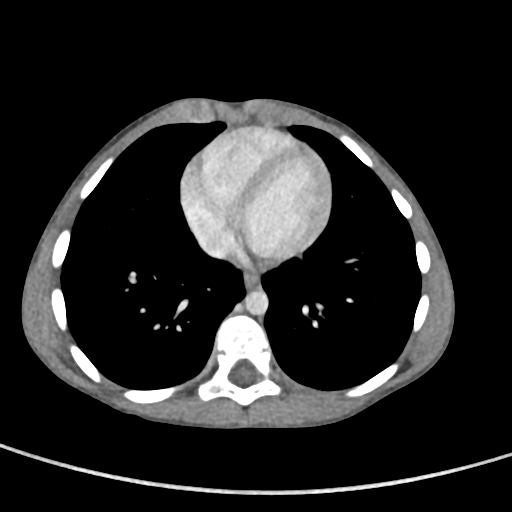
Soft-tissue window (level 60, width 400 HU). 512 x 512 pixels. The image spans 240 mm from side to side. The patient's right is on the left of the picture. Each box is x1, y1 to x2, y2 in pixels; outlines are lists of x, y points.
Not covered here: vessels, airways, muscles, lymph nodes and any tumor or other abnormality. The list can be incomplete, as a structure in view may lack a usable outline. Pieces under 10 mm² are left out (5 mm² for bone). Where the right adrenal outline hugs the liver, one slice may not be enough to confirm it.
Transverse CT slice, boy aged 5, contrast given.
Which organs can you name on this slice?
Spinal canal, right lung, left lung, heart and esophagus.
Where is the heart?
Outline [245, 126, 273, 128, 294, 137, 317, 155, 330, 180, 327, 220, 315, 239, 299, 253, 256, 271, 242, 269, 228, 259, 207, 253, 187, 221, 180, 197, 182, 175, 190, 161, 216, 137].
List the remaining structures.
Spinal canal: x1=229 y1=359 x2=258 y2=388
Right lung: outline [215, 122, 221, 123, 223, 128, 195, 151, 181, 170, 175, 184, 177, 202, 187, 231, 199, 250, 212, 260, 228, 264, 241, 275, 243, 296, 217, 324, 209, 354, 194, 375, 178, 383, 151, 389, 123, 385, 101, 371, 84, 352, 68, 322, 62, 273, 76, 219, 113, 164, 143, 136, 163, 126] with a hole [131, 269, 140, 274, 140, 281, 125, 294, 123, 289, 128, 285, 125, 275] with a hole [186, 296, 190, 298, 190, 304, 178, 319, 184, 329, 179, 334, 173, 329, 170, 318, 177, 303] with a hole [159, 320, 167, 320, 171, 325, 161, 335, 151, 330]
Left lung: outline [297, 126, 328, 134, 376, 176, 409, 227, 419, 272, 419, 296, 411, 328, 397, 356, 370, 377, 336, 389, 314, 387, 288, 374, 276, 358, 266, 328, 270, 296, 262, 280, 304, 262, 330, 232, 336, 210, 334, 175, 318, 150, 293, 131] with a hole [361, 250, 366, 252, 356, 263, 359, 272, 341, 262] with a hole [311, 297, 327, 308, 324, 313, 326, 319, 318, 319, 319, 330, 314, 330, 299, 311, 302, 303]
Esophagus: x1=245 y1=273 x2=258 y2=289
Bones: x1=51 y1=289 x2=65 y2=329; x1=52 y1=231 x2=69 y2=266; x1=71 y1=346 x2=99 y2=381; outline [109, 159, 111, 159, 111, 162, 98, 182, 86, 196, 82, 197, 82, 188, 100, 166]; x1=125 y1=388 x2=174 y2=403; outline [239, 316, 250, 318, 261, 328, 268, 346, 262, 350, 270, 354, 269, 378, 279, 388, 279, 392, 257, 397, 248, 404, 238, 403, 227, 396, 203, 400, 200, 397, 199, 388, 213, 378, 219, 368, 217, 357, 219, 354, 225, 354, 223, 350, 217, 348, 219, 330, 226, 320] with a hole [245, 357, 256, 366, 263, 377, 257, 384, 243, 389, 230, 383, 227, 374, 239, 358]; outline [342, 136, 346, 136, 354, 141, 371, 160, 372, 164, 368, 165, 362, 161, 342, 141]; outline [392, 365, 396, 366, 394, 373, 382, 384, 371, 391, 361, 395, 348, 395, 350, 391, 362, 385]; x1=392 y1=190 x2=411 y2=217; x1=414 y1=296 x2=428 y2=330; x1=416 y1=242 x2=430 y2=272
Skin surface: outline [187, 98, 224, 101, 264, 98, 303, 106, 350, 129, 396, 173, 429, 222, 445, 257, 453, 286, 451, 335, 442, 354, 427, 371, 361, 411, 333, 423, 287, 429, 195, 431, 158, 425, 112, 408, 66, 383, 40, 360, 26, 338, 21, 303, 28, 267, 46, 225, 80, 172, 108, 142, 150, 112]